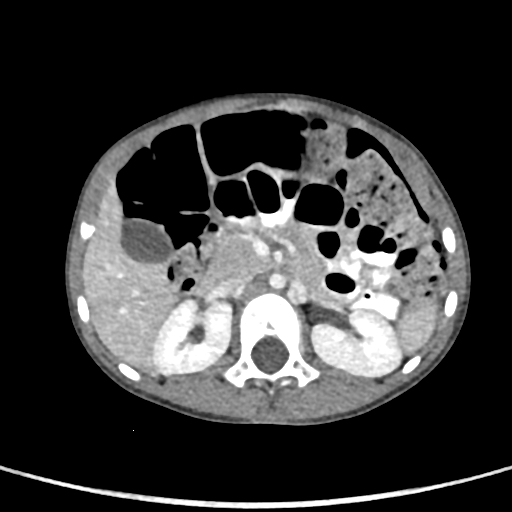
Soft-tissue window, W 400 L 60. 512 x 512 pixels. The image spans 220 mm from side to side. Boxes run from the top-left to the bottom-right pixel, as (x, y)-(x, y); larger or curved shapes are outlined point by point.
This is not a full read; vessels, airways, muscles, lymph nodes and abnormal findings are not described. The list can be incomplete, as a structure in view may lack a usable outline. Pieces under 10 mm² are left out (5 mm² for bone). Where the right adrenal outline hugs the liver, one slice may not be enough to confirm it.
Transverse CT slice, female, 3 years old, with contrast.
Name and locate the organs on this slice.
Vertebral canal at (252, 337)-(288, 372). The liver is at outline (110, 183) (119, 214) (115, 236) (119, 249) (132, 264) (162, 270) (175, 296) (175, 302) (151, 340) (149, 361) (155, 375) (127, 364) (104, 344) (95, 330) (86, 299) (84, 254) (96, 226) (102, 196); area 16.3 cm². The gallbladder is at (118, 218)-(172, 265); area 3.8 cm². The spleen is at (397, 308)-(436, 356); area 2.7 cm². Stomach at outline (260, 106) (283, 107) (304, 115) (310, 154) (307, 166) (291, 173) (254, 166) (228, 177) (213, 177) (202, 155) (198, 122) (223, 112); area 12.3 cm². The pancreas is at (212, 234)-(258, 265); area 2.0 cm². Duodenum: outline (289, 254) (300, 254) (317, 261) (322, 267) (320, 281) (316, 285) (311, 286) (279, 269) (256, 275) (230, 274) (222, 278) (207, 294) (203, 296) (196, 295) (197, 286) (209, 264) (221, 267) (256, 260) (279, 262); area 4.1 cm². Small bowel at outline (255, 167) (334, 186) (365, 218) (395, 238) (397, 253) (389, 288) (401, 299) (401, 305) (393, 324) (375, 310) (348, 309) (322, 296) (318, 286) (325, 273) (323, 264) (296, 249) (282, 236) (276, 234) (271, 239) (256, 239) (247, 233) (226, 233) (211, 251) (207, 230) (213, 220) (213, 181) (238, 176); area 27.5 cm². Large bowel: outline (189, 121) (195, 126) (199, 152) (211, 186) (212, 215) (205, 230) (210, 257) (193, 295) (179, 299) (164, 269) (174, 255) (170, 235) (161, 224) (149, 219) (121, 217) (114, 177) (118, 167) (152, 136) (164, 128); outline (309, 114) (364, 128) (393, 152) (430, 212) (445, 252) (448, 279) (441, 319) (432, 309) (423, 306) (411, 307) (399, 314) (404, 301) (391, 285) (399, 250) (397, 239) (367, 218) (338, 187) (302, 175) (311, 163); area 41.3 cm². Right kidney at outline (185, 299) (192, 299) (197, 304) (195, 322) (185, 336) (188, 342) (198, 344) (204, 340) (203, 315) (208, 307) (218, 301) (227, 301) (231, 306) (229, 341) (223, 354) (206, 368) (191, 373) (163, 375) (152, 363) (152, 347) (167, 316); area 8.0 cm². Left kidney at outline (359, 309) (379, 314) (391, 325) (402, 355) (402, 360) (396, 368) (378, 377) (359, 376) (333, 366) (322, 360) (312, 346) (312, 330) (320, 323) (331, 324) (360, 341) (363, 336) (348, 320) (349, 314); area 7.9 cm². Bone: (78, 300)-(88, 318); (81, 224)-(92, 237); (121, 366)-(137, 378); outline (264, 294) (280, 296) (291, 306) (297, 316) (301, 356) (316, 372) (315, 377) (304, 384) (290, 375) (275, 376) (286, 363) (289, 354) (285, 344) (274, 335) (263, 336) (251, 350) (251, 359) (262, 373) (260, 377) (250, 378) (240, 385) (234, 384) (227, 377) (227, 372) (239, 359) (242, 349) (240, 340) (242, 314) (252, 300); (405, 359)-(417, 371); (443, 230)-(455, 249); (446, 294)-(456, 313). Body surface (skin): outline (266, 93) (305, 94) (332, 100) (357, 110) (408, 140) (429, 163) (449, 195) (461, 222) (469, 254) (469, 301) (459, 332) (443, 358) (420, 381) (390, 401) (360, 415) (331, 423) (218, 423) (184, 415) (143, 399) (111, 379) (88, 354) (76, 332) (66, 299) (64, 262) (68, 234) (82, 187) (102, 155) (141, 126) (195, 102) (234, 94).